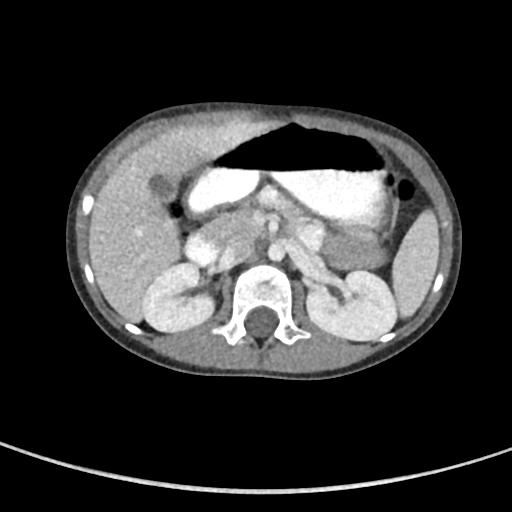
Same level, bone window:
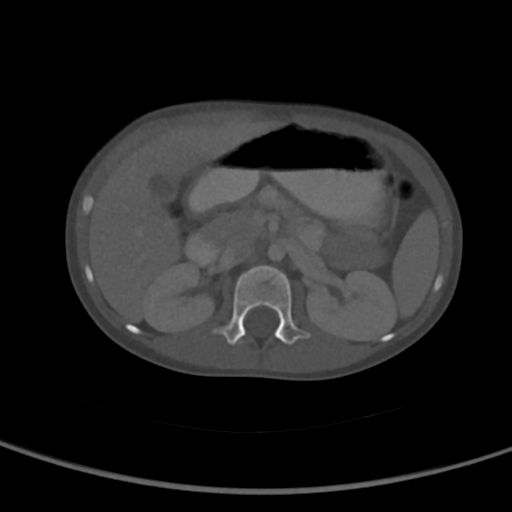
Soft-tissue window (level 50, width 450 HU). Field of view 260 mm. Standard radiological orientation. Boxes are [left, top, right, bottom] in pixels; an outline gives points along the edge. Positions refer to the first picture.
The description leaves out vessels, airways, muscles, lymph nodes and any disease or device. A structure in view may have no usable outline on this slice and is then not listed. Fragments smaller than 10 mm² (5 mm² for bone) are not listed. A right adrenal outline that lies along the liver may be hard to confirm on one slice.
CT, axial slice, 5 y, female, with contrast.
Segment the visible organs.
Spinal canal: [246, 306, 276, 335]. Liver at outline 272,121 277,123 230,146 192,171 178,175 169,170 157,170 147,176 147,192 167,211 179,238 180,255 144,290 139,323 119,314 100,290 89,256 92,211 111,173 140,147 174,128; 34.8 cm². The gallbladder is at [147, 172, 178, 201]; 2.0 cm². Spleen at outline 427,209 433,213 438,230 435,271 431,284 417,309 409,317 402,319 399,316 394,294 392,267 404,237 420,214; 8.9 cm². Stomach: outline 289,121 360,134 382,152 387,168 381,182 389,199 390,214 387,225 375,241 365,242 348,235 268,177 247,197 218,207 200,219 192,219 185,214 182,197 206,164 241,142; 38.0 cm². Pancreas at outline 247,202 254,203 252,222 256,226 260,226 265,229 264,236 237,237 221,244 204,229 207,224 217,217 236,210; [280, 204, 300, 228]; [329, 259, 361, 269]; 5.2 cm². Duodenum: [184, 230, 220, 266]; 2.6 cm². The small intestine is at [256, 185, 293, 209]; outline 303,216 317,218 325,225 325,230 329,233 338,233 363,244 378,244 388,249 391,260 378,267 366,267 349,259 330,256 321,251 311,251 298,239 295,233 296,223; 7.6 cm². The large intestine is at [167, 200, 183, 219]; [180, 229, 189, 238]; outline 391,170 399,176 407,177 414,184 416,189 415,193 408,202 403,202 397,199 395,191 384,184 384,177; 2.4 cm². Right kidney at outline 181,263 195,265 198,268 199,277 196,285 184,289 177,295 179,297 208,295 214,301 214,310 207,319 188,329 176,332 160,331 146,321 142,310 143,297 148,287 163,272; 8.9 cm². The left kidney is at outline 360,270 377,276 391,292 396,309 392,327 386,333 368,340 346,339 318,327 307,311 308,291 321,290 333,296 337,304 342,306 358,295 347,288 345,278 350,272; 11.0 cm². The bones are at [83, 196, 93, 213]; [85, 265, 93, 282]; [125, 323, 140, 334]; outline 260,265 271,266 285,275 291,292 291,319 297,328 309,333 309,337 297,339 291,344 284,343 277,338 274,335 280,322 277,312 263,304 251,308 245,315 243,320 245,334 240,338 240,342 238,340 231,344 221,333 212,331 225,326 232,318 238,278 251,268; [380, 333, 394, 341]; [433, 274, 442, 291]. The skin surface is at outline 215,100 307,104 356,112 395,126 425,149 443,174 457,206 461,224 461,258 451,298 439,318 422,336 395,355 353,373 324,379 279,379 199,375 173,370 132,353 98,326 76,292 66,255 68,208 82,172 109,140 138,118 169,106.